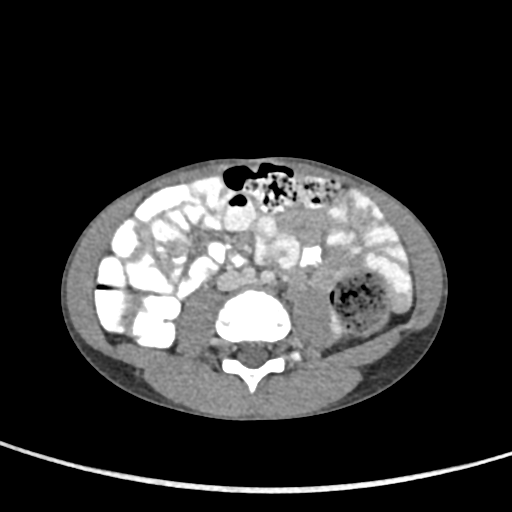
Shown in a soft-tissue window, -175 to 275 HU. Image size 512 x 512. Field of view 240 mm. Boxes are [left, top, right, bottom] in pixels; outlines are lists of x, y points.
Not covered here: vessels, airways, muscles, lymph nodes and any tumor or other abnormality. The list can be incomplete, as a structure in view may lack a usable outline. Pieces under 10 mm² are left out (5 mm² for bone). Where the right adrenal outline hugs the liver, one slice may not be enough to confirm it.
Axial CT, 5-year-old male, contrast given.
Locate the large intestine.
Outline 129,217 137,221 141,244 123,264 126,285 133,290 176,296 181,301 181,312 174,323 175,339 167,348 140,345 124,334 106,331 97,317 94,289 98,267 113,232; outline 256,160 284,162 347,180 351,186 324,208 291,205 272,215 260,210 250,196 242,191 195,194 189,190 189,183 197,178; outline 361,271 374,272 383,281 389,301 389,315 386,325 380,330 366,336 352,337 347,335 338,323 329,303 329,291 343,277.
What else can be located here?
- Small intestine: outline 181,183 185,183 195,196 244,193 267,216 277,216 293,206 321,211 352,188 361,189 379,206 401,239 412,275 411,307 403,313 392,311 387,286 374,269 348,273 328,289 311,282 293,289 271,267 257,264 234,266 226,260 216,273 185,299 176,294 130,287 124,266 142,245 141,229 134,211 151,194
- Bones: outline 246,290 262,291 281,304 290,323 290,328 284,337 275,341 229,341 217,332 216,321 220,310 228,300; outline 280,357 283,358 284,361 283,370 280,372 268,372 259,380 255,389 252,392 250,391 248,385 239,374 225,372 222,368 222,363 225,359 237,360 247,368 256,369 262,366 268,360
- Skin surface: outline 270,155 297,156 298,159 327,164 362,178 402,203 426,228 441,254 447,279 443,317 426,352 401,378 367,399 334,411 290,419 230,421 193,415 142,399 111,382 81,353 70,335 62,311 64,269 84,229 112,201 168,171 197,162 218,160 219,157